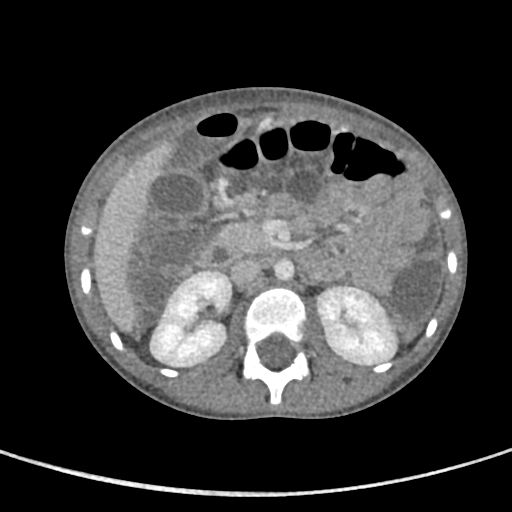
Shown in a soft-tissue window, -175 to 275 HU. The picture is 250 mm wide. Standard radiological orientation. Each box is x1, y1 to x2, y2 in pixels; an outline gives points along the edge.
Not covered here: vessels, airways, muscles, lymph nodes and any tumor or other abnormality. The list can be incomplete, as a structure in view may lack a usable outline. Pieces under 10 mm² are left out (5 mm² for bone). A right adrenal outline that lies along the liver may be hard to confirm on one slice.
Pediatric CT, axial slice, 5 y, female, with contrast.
Anatomy:
Liver: outline [169, 144, 172, 145, 169, 157, 145, 184, 141, 217, 127, 256, 127, 284, 136, 307, 136, 317, 133, 326, 126, 331, 110, 318, 100, 296, 94, 262, 96, 234, 108, 198, 123, 174, 149, 151]. Large intestine at outline [147, 217, 198, 222, 203, 226, 204, 233, 196, 258, 197, 269, 173, 289, 158, 319, 150, 327, 141, 328, 138, 323, 138, 306, 130, 287, 128, 266, 136, 235]; outline [307, 119, 321, 120, 337, 133, 356, 132, 377, 142, 403, 159, 407, 171, 397, 178, 381, 173, 365, 181, 348, 181, 330, 170, 333, 158, 330, 151, 296, 152, 281, 159, 262, 162, 249, 170, 226, 167, 217, 160, 236, 140]; outline [395, 313, 398, 313, 414, 322, 421, 322, 418, 333, 409, 342, 402, 341, 392, 322, 391, 317]. Gallbladder at outline [168, 168, 191, 170, 204, 178, 209, 189, 209, 205, 203, 215, 178, 219, 159, 216, 150, 210, 146, 200, 148, 184, 157, 173]. Right kidney at outline [203, 271, 221, 272, 230, 281, 230, 299, 223, 311, 219, 312, 211, 300, 201, 299, 197, 304, 196, 314, 199, 320, 220, 323, 226, 331, 225, 341, 218, 352, 197, 365, 185, 368, 169, 366, 150, 352, 150, 340, 174, 291, 191, 276]. Duodenum at outline [213, 242, 229, 244, 242, 251, 276, 247, 290, 250, 294, 252, 294, 254, 292, 257, 281, 257, 271, 267, 266, 268, 260, 266, 252, 260, 246, 260, 234, 263, 227, 268, 207, 269, 200, 265, 199, 256, 204, 247]. Pancreas: outline [245, 222, 252, 223, 261, 229, 267, 238, 268, 245, 256, 248, 242, 249, 232, 243, 226, 241, 219, 241, 217, 239, 223, 227]. Spinal canal: outline [272, 336, 279, 336, 284, 338, 291, 347, 291, 356, 289, 360, 285, 364, 280, 366, 268, 365, 260, 357, 259, 350, 261, 343]. Small intestine: outline [300, 167, 322, 167, 330, 176, 353, 184, 379, 176, 398, 180, 416, 175, 424, 181, 441, 229, 445, 258, 438, 299, 425, 316, 417, 320, 399, 311, 390, 312, 373, 293, 356, 285, 320, 285, 322, 274, 317, 270, 307, 282, 303, 280, 293, 260, 297, 252, 324, 249, 340, 236, 362, 230, 366, 207, 362, 203, 351, 203, 332, 226, 313, 235, 293, 235, 284, 220, 266, 209, 265, 200, 270, 193, 280, 192, 287, 177]. The left kidney is at outline [338, 285, 364, 290, 380, 303, 397, 336, 397, 347, 391, 358, 375, 365, 360, 365, 341, 358, 329, 347, 317, 310, 317, 298, 324, 290]. Bones at x1=81 y1=269 x2=90 y2=293; x1=110 y1=332 x2=122 y2=349; x1=161 y1=369 x2=177 y2=376; outline [275, 288, 293, 292, 303, 304, 305, 318, 297, 327, 301, 337, 295, 341, 281, 331, 271, 332, 254, 344, 259, 362, 271, 372, 278, 373, 289, 367, 301, 352, 307, 367, 307, 373, 301, 379, 294, 378, 286, 383, 282, 389, 280, 401, 276, 404, 271, 402, 270, 390, 264, 381, 259, 378, 247, 378, 244, 375, 244, 361, 250, 342, 246, 329, 248, 310, 258, 296]; x1=374 y1=363 x2=390 y2=372; x1=426 y1=319 x2=436 y2=336; x1=447 y1=252 x2=456 y2=272. Skin surface at outline [253, 86, 320, 92, 354, 102, 391, 120, 414, 137, 434, 159, 461, 210, 467, 243, 466, 281, 459, 311, 447, 337, 431, 361, 409, 383, 387, 398, 353, 413, 326, 418, 230, 420, 201, 417, 172, 408, 138, 390, 105, 361, 82, 329, 72, 305, 64, 264, 66, 227, 78, 190, 98, 157, 125, 130, 157, 110, 201, 94].